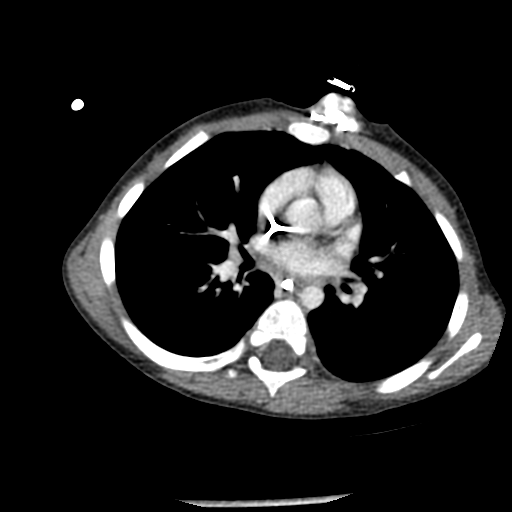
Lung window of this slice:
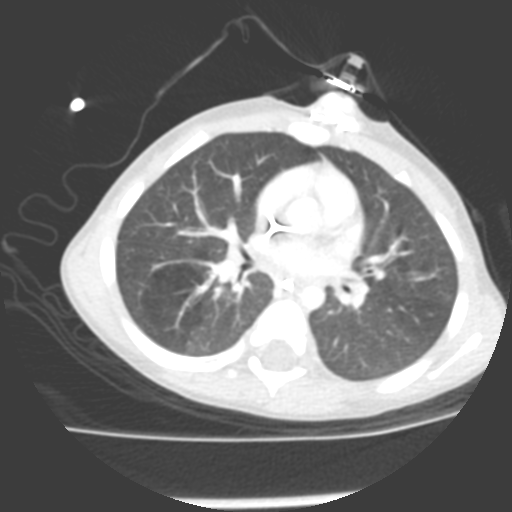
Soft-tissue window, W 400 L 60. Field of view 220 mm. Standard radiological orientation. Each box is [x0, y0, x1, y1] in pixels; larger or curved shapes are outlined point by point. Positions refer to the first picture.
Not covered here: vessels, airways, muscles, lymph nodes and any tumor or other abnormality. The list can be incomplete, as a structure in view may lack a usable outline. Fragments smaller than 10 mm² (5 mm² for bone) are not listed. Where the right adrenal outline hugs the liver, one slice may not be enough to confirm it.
Transverse CT slice, 2-year-old male, IV and oral contrast given.
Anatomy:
Spinal canal: [259, 339, 296, 371]. The right lung is at outline 228,132 282,132 290,136 291,166 269,180 259,192 255,201 254,228 247,236 240,235 231,217 222,229 210,225 197,198 195,212 204,228 197,231 181,229 178,233 215,236 227,244 221,261 204,263 209,267 208,277 195,288 196,294 202,294 217,282 213,288 213,298 216,299 224,290 223,284 228,283 238,301 244,290 251,287 248,275 262,272 273,283 271,299 231,346 210,355 186,355 153,341 128,312 116,280 118,232 126,215 146,189 171,166 213,138 with a hole 235,173 241,180 238,196 233,191 230,177. Left lung at outline 302,144 353,150 378,164 423,203 455,260 457,293 443,331 418,359 389,375 364,381 345,379 332,372 318,354 308,317 324,303 327,291 332,290 342,304 356,310 369,290 364,275 353,267 360,255 364,216 352,182 328,160 300,162 with a hole 394,242 397,243 396,254 378,265 384,271 384,276 378,280 365,259 386,253. Heart at outline 308,165 332,168 350,185 357,201 361,222 359,238 347,269 338,275 288,271 267,259 252,243 264,190 283,173. Esophagus at [278, 274, 298, 296]. Bones: [100, 238, 114, 284]; [118, 183, 143, 216]; outline 125,320 153,344 178,356 190,358 213,357 233,350 241,342 243,343 243,347 237,358 213,370 189,371 172,369 160,365 151,359 135,344 124,326 123,323; outline 201,131 207,136 207,138 180,158 166,166 166,162 174,153; [229, 370, 235, 377]; outline 251,357 255,357 259,361 260,367 267,371 288,372 296,368 301,368 305,371 300,376 286,381 279,386 272,395 266,384 251,369 249,365 249,360; [250, 300, 305, 354]; [289, 122, 328, 143]; outline 422,361 427,361 429,363 425,370 413,381 395,391 382,392 379,390 381,385 386,380; [397, 172, 407, 182]; outline 476,333 480,334 481,338 479,343 473,349 459,356 435,377 430,378 428,376 448,361 468,339; outline 437,213 440,214 448,222 454,231 461,248 461,258 459,259 457,257 450,245 436,218; [449, 294, 467, 336]. The skin surface is at outline 335,90 345,92 365,114 408,142 439,171 461,202 503,306 501,326 485,364 466,381 408,405 367,416 316,420 269,417 206,403 172,390 144,374 112,349 74,306 64,283 63,264 75,237 130,166 153,144 184,122 237,102 272,99 302,105.